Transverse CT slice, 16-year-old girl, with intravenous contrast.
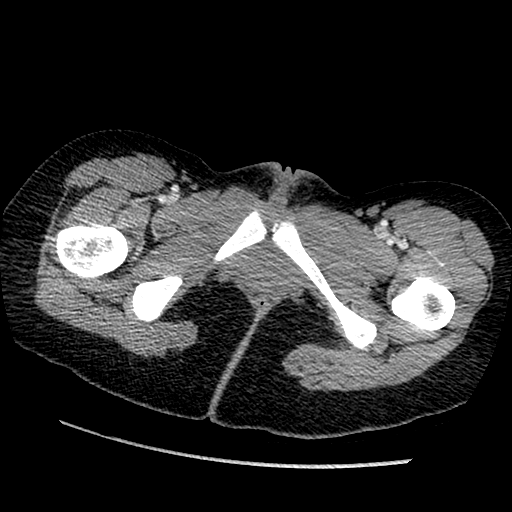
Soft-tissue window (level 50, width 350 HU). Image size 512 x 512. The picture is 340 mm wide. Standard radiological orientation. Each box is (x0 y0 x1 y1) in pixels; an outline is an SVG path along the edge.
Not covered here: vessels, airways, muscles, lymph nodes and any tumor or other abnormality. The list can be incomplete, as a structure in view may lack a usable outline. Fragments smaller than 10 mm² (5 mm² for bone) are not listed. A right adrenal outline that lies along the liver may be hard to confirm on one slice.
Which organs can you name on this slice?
Rectum, upper right femur and upper left femur.
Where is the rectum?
At (250 291 275 315).
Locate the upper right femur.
Outline M73 227L92 229L109 227L116 229L124 237L127 245L124 259L115 268L96 275H81L68 269L58 255L57 238L62 230Z.
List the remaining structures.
- Upper left femur: (393 278 454 329)
- Remaining bones: (92 224 99 228); (132 276 181 320); outline M253 212H255L258 215L264 227L265 232L263 237L260 240L234 252L227 257L217 259L216 255L220 248L235 233L244 220Z; outline M283 223L290 224L295 229L302 247L314 262L336 298L348 309L374 325L375 336L371 342L363 347H358L347 338L335 310L326 297L308 275L274 240L275 231Z
- Body surface (skin): outline M112 129L155 136L191 152L218 170L262 162L305 170L345 194H361L402 182L435 180L458 184L483 196L510 224V296L489 359L470 394L448 411L400 427L335 439H291L263 431L229 429L208 421L173 417L139 407L93 387L70 371L22 347L14 337L1 296V215L26 179L55 151L85 134Z